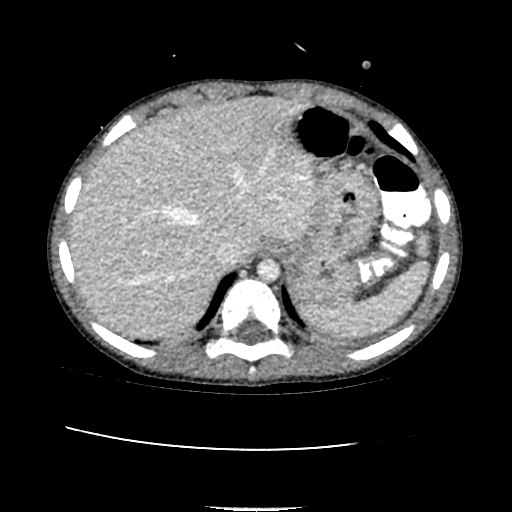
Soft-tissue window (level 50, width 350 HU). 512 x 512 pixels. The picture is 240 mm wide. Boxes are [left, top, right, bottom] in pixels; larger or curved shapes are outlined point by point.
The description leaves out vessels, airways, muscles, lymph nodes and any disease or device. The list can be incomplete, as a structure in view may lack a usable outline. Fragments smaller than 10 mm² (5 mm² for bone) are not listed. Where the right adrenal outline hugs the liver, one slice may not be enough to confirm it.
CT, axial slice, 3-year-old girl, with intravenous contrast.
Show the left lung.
Outline 375,125 379,126 390,138 393,139 400,146 401,150 389,145 383,139 381,139 373,128.
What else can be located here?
Vertebral canal: outline 247,319 255,319 260,321 264,328 263,338 260,341 253,344 241,341 237,335 239,325 242,321
Right lung: outline 229,276 231,276 230,282 222,291 222,294 214,311 210,316 208,316 207,314 213,302 216,299 217,293 220,289 223,280
Esophagus: [258, 241, 287, 258]
Liver: outline 249,97 309,102 287,123 289,142 312,159 317,167 313,210 305,234 296,243 262,236 249,255 218,272 201,315 178,333 144,338 113,329 86,301 72,262 72,220 89,175 118,141 147,124 206,104
Spleen: outline 422,229 428,232 430,238 427,256 429,273 415,302 393,325 370,335 341,338 317,330 301,317 297,310 297,305 301,302 342,306 376,295 418,259 416,239
Stomach: outline 343,170 354,170 367,177 378,199 378,218 371,239 349,258 357,270 359,289 356,296 345,303 302,300 294,295 292,282 302,245 314,232 311,223 316,188 321,180
Large bowel: outline 313,105 327,106 344,115 353,129 381,152 397,156 410,165 429,199 429,217 417,229 407,255 394,269 369,283 362,282 356,263 376,245 382,226 382,203 371,173 373,159 360,156 319,159 300,150 290,139 290,120
Bone: [59, 241, 74, 281]; [65, 178, 81, 212]; outline 93,323 100,325 112,333 137,346 151,350 154,352 153,355 149,357 137,357 122,351 106,341 94,329 92,325; [104, 116, 135, 144]; outline 221,338 231,340 236,343 243,343 249,346 255,345 257,343 263,343 278,339 287,347 290,354 289,356 287,356 281,353 272,353 253,360 239,357 232,353 221,353 214,357 210,357 206,351 209,346 208,345 214,344; outline 246,279 261,282 271,291 279,309 276,331 250,314 232,328 224,329 221,312 223,304 231,289 237,283; outline 410,326 412,326 413,328 408,336 392,348 367,359 355,359 350,357 350,354 375,344; [389, 124, 417, 153]; [433, 253, 449, 288]; [434, 190, 450, 222]
Body surface (skin): outline 210,78 311,79 348,88 397,116 437,162 457,206 462,240 461,267 455,291 444,313 427,335 406,353 371,373 342,381 267,387 195,385 153,379 127,369 90,343 71,322 54,291 47,260 49,221 66,174 96,133 124,108 169,86